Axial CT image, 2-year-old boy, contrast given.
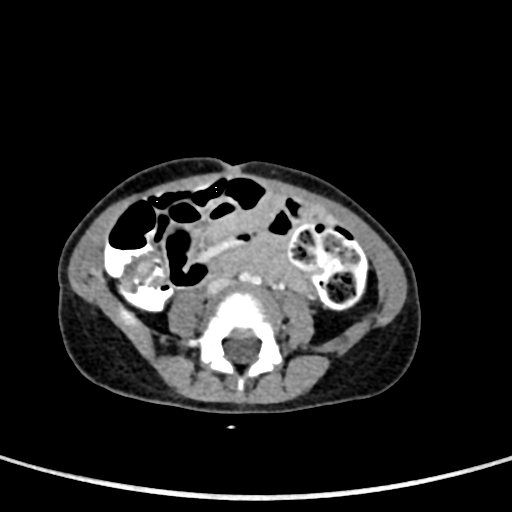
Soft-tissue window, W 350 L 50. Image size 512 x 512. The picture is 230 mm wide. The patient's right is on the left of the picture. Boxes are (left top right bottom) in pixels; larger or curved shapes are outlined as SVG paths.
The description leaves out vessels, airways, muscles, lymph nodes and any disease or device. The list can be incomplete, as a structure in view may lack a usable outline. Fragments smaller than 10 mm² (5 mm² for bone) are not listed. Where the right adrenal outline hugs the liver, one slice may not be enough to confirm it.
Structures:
Large intestine: outline M139 198L145 199L154 208L156 224L150 241L153 251L139 258L133 264L132 270L136 276L143 278L154 269L155 257L164 261L167 281L174 294L164 303L163 310L159 313L137 308L127 302L118 292L115 278L105 269L104 240L107 230L118 215Z; outline M312 221L336 223L346 227L367 257L363 293L347 308L333 309L327 306L320 299L313 278L288 258L287 252L293 233L303 223Z
Small intestine: outline M222 175L253 178L278 194L312 202L336 219L333 222L320 218L301 221L287 242L285 256L311 278L315 300L283 282L267 285L260 275L248 269L233 277L218 276L195 290L173 287L168 280L167 264L159 255L151 258L153 267L146 275L139 276L134 271L139 260L156 250L152 242L158 225V211L146 196L159 191L203 186Z
Skeleton: outline M234 294L249 296L254 301L262 319L272 331L280 360L267 371L255 375L250 373L251 367L259 358L262 342L249 327L235 326L221 340L223 357L229 363L230 371L215 369L202 358L200 340L216 316L221 304Z
Outer skin contour: outline M193 157L212 158L230 164L273 163L317 176L359 204L394 238L415 276L420 328L413 357L391 386L370 397L320 407L279 413L223 415L126 397L97 385L76 367L64 345L58 317V266L68 238L84 216L127 178L163 162Z